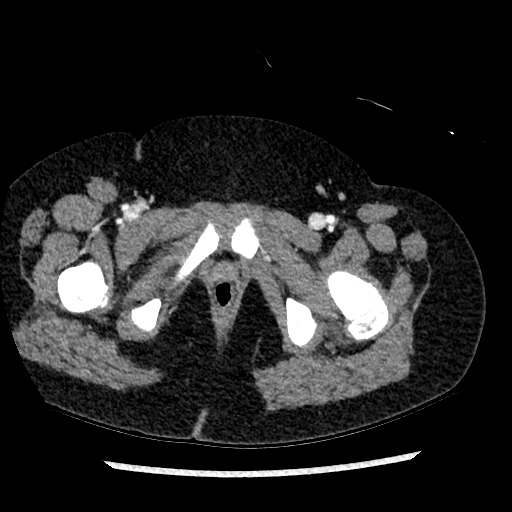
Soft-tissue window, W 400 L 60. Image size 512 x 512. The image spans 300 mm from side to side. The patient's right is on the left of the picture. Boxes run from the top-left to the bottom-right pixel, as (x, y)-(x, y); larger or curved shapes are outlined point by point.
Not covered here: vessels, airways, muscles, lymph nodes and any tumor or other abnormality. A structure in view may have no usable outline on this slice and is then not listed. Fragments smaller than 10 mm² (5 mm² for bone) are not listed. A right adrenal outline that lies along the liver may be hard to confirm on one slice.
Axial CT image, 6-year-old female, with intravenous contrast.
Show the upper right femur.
Outline (84, 263) (94, 263) (99, 267) (103, 275) (103, 280) (108, 287) (108, 297) (103, 306) (97, 306) (83, 312) (73, 312) (64, 307) (61, 302) (58, 291) (58, 278) (66, 268); area 7.0 cm².
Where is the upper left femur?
Outline (336, 271) (346, 272) (366, 281) (381, 296) (387, 308) (388, 317) (384, 326) (376, 334) (367, 338) (356, 339) (350, 333) (347, 327) (348, 320) (335, 303) (328, 287) (328, 278); area 9.2 cm².
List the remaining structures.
- Rectum: outline (218, 282) (229, 282) (233, 286) (233, 296) (230, 303) (225, 308) (221, 308) (218, 306) (214, 295) (215, 285); area 1.5 cm²
- Remaining bones: outline (156, 298) (160, 301) (160, 307) (157, 313) (155, 325) (150, 330) (142, 329) (133, 322) (131, 318) (131, 312) (133, 309) (138, 308); outline (208, 224) (211, 224) (213, 226) (216, 233) (219, 236) (216, 248) (189, 273) (180, 279) (178, 277) (178, 274) (185, 260); outline (246, 218) (249, 221) (254, 231) (254, 234) (258, 239) (259, 244) (256, 252) (250, 258) (235, 251) (231, 246) (231, 236) (235, 231) (235, 228) (240, 224) (242, 220); outline (288, 298) (307, 307) (316, 324) (313, 335) (303, 345) (295, 344) (290, 339) (287, 332) (286, 301)
- Body surface (skin): outline (207, 114) (266, 118) (301, 128) (340, 150) (373, 179) (416, 190) (449, 213) (472, 247) (485, 292) (485, 316) (477, 349) (467, 371) (451, 390) (366, 427) (318, 439) (257, 448) (169, 439) (119, 429) (69, 413) (44, 397) (22, 359) (1, 297) (1, 213) (13, 184) (41, 159) (80, 140) (108, 132) (141, 134) (168, 120)